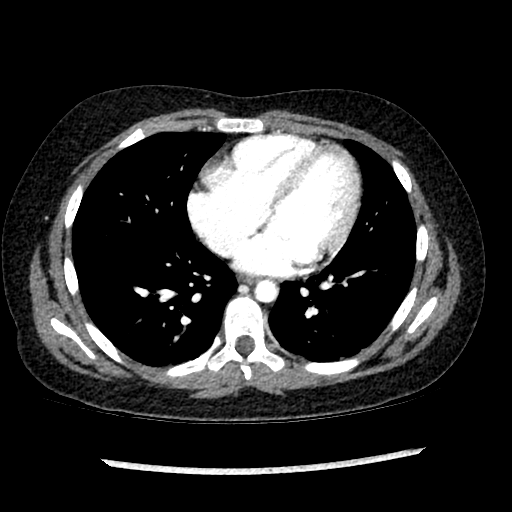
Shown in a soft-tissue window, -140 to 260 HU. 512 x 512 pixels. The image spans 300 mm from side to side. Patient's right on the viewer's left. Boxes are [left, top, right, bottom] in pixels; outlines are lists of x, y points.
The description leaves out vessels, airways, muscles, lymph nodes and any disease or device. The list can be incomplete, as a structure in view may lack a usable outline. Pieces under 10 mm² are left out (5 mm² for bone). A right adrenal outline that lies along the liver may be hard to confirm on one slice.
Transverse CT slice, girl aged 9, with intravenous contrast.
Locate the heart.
Outline 264,134 295,134 330,140 353,157 360,171 361,201 347,237 327,265 307,275 270,277 236,269 209,249 190,223 188,197 206,162 235,140; area 69.1 cm².
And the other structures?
Vertebral canal: [235, 335, 254, 353]
Right lung: outline 166,132 206,132 224,136 223,142 204,161 191,183 185,200 185,213 193,239 227,267 236,287 223,306 219,328 206,349 194,357 186,355 153,365 123,351 90,316 80,290 72,238 82,199 103,167 123,150 with a hole 193,271 212,275 212,284 206,288 203,285 205,281 195,276 with a hole 133,285 169,287 180,294 169,302 158,304 152,296 141,298 131,288 with a hole 195,291 202,293 202,299 193,304 189,298 with a hole 178,309 192,322 178,341 169,346 173,332 181,328; area 85.8 cm²
Left lung: outline 347,141 361,144 374,152 400,183 415,225 415,256 407,290 377,336 350,355 339,349 334,359 315,361 306,353 291,351 280,343 270,326 270,313 285,282 299,283 297,291 307,298 310,288 305,284 310,279 318,283 316,287 324,292 335,286 346,288 349,280 360,278 367,272 378,272 377,268 364,267 338,279 330,271 324,273 348,240 366,191 360,161 with a hole 313,302 317,303 320,312 307,320 303,312; area 50.4 cm²
Esophagus: [236, 273, 256, 284]
Bone: outline 52,318 55,318 71,329 82,343 91,351 94,357 91,358 72,338 57,332 50,323; [64, 258, 77, 293]; outline 79,186 81,189 81,198 79,205 72,222 67,227 65,223 66,208 72,194; outline 86,324 90,324 96,328 112,344 117,352 120,361 117,361 109,356 92,339 87,330; [119, 128, 144, 147]; outline 239,297 248,297 259,307 264,322 263,342 270,353 283,361 283,366 274,371 263,362 249,362 247,357 255,347 254,339 248,334 242,334 235,339 234,343 235,350 242,358 241,361 230,359 216,371 211,370 206,364 202,369 182,376 169,375 168,371 171,368 192,361 207,352 212,347 216,337 219,338 220,342 211,351 208,360 225,346 226,310 228,305; [217, 118, 262, 131]; [241, 365, 251, 379]; [305, 359, 357, 374]; outline 414,288 416,289 416,294 413,305 405,319 395,329 393,329 392,321 396,312; [393, 162, 411, 191]; outline 434,297 436,299 436,304 431,313 410,333 408,331 408,328 419,311 430,299; [416, 226, 428, 259]
Body surface (skin): outline 147,84 186,86 235,96 317,88 353,90 387,100 411,115 436,141 461,180 475,211 483,242 485,283 479,315 462,351 442,376 416,393 373,409 279,423 184,423 146,419 101,411 58,395 43,385 22,358 14,322 1,290 1,222 34,154 72,108 101,92